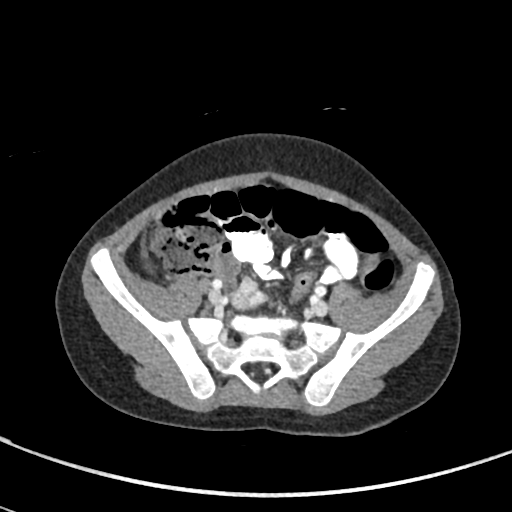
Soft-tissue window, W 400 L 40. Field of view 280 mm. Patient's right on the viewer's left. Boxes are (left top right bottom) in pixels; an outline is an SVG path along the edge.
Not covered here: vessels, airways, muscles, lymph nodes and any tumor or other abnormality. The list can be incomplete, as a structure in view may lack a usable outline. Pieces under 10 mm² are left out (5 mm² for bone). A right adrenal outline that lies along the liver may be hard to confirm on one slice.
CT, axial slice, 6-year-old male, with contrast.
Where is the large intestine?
Outline M200 193L210 194L208 211L221 226L224 235L213 253L219 271L213 275L191 273L174 279L149 274L140 255V238L145 222L169 204Z; (271 188 324 240); outline M312 270L316 273V276L312 281L309 290L297 302L290 303L288 301V298L296 275L301 272Z; outline M358 212L365 214L378 226L394 254L396 265L394 281L388 288L379 292L369 291L361 285L358 276L359 252L345 231L349 219Z.
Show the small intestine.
Outline M258 183H268L277 188L270 206L271 220L284 236L298 242L316 240L324 231L326 218L319 198L334 200L356 210L343 230L357 252L355 275L349 280L323 284L320 276L331 263L329 258L320 252L306 261L304 249L298 245L290 253L291 262L281 272L286 283L280 279L263 280L251 263H242L237 279L241 282L247 275L254 278L268 298L246 311L234 308L223 291L221 266L215 254L226 234L210 211L212 195L221 189H237Z.
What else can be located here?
- Skeleton: outline M103 248L107 250L113 267L125 288L152 317L163 322L175 320L180 322L213 382L214 389L209 396L202 399L192 393L180 368L165 346L104 285L91 261L93 255Z; outline M237 316L289 319L294 322V326L281 329L279 334H257L277 340L289 352L297 351L307 344L302 327L305 322L338 328L340 332L337 339L322 352L310 349L315 354L316 361L304 373L295 377H282L268 387H264V384L279 372L281 366L275 361L262 359L243 362L239 368L259 387L254 391L239 376L225 373L215 366L208 357V349L215 343H202L188 323L190 318L218 319L222 324L218 341L224 346L238 349L253 335L233 326L232 321Z; outline M421 262L428 265L434 273L425 296L415 311L358 358L325 404L310 403L305 392L312 376L335 357L348 332L366 334L394 313L408 293L417 266Z
- Outer skin contour: outline M260 132L316 139L352 156L410 211L447 265L460 312L459 345L453 366L431 398L385 427L349 437H299L268 431L208 432L158 425L127 415L103 402L85 386L68 359L58 327L55 296L62 269L85 232L126 194L182 154L221 138Z